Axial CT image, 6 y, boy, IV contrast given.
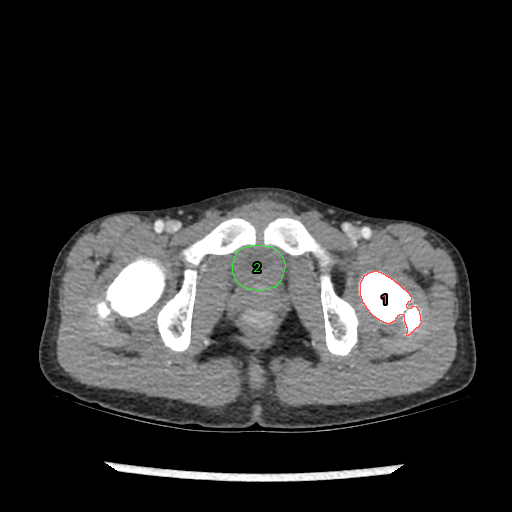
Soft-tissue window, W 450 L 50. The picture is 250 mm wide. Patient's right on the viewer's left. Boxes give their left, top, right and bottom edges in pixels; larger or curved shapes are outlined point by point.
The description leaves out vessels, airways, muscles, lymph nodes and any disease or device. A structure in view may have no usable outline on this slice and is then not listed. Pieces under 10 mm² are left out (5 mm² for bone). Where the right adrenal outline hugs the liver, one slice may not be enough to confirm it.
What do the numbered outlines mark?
1: left proximal femur
2: urinary bladder
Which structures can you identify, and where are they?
| Organ or tissue | Where |
|---|---|
| Urinary bladder | left=232, top=245, right=285, bottom=290 |
| Rectum | left=238, top=307, right=275, bottom=340 |
| Prostate | left=241, top=290, right=274, bottom=306 |
| Right proximal femur | left=96, top=303, right=110, bottom=317; outline (141, 256) (152, 258) (161, 264) (165, 272) (165, 285) (158, 299) (151, 306) (136, 315) (125, 316) (117, 312) (112, 307) (112, 303) (106, 299) (107, 289) (128, 265) |
| Left proximal femur | outline (372, 271) (378, 271) (390, 277) (411, 296) (411, 300) (406, 306) (408, 308) (412, 306) (417, 307) (421, 323) (410, 334) (406, 335) (407, 328) (402, 314) (398, 315) (394, 321) (386, 323) (373, 316) (362, 302) (360, 282) (364, 275) |
| Other bones | left=157, top=270, right=196, bottom=351; outline (233, 218) (245, 220) (253, 226) (255, 230) (255, 243) (253, 245) (242, 245) (227, 254) (206, 253) (197, 264) (186, 259) (184, 253) (185, 250) (203, 239) (221, 223); outline (278, 218) (290, 218) (297, 220) (323, 251) (327, 261) (324, 263) (326, 260) (321, 255) (318, 255) (311, 250) (293, 255) (277, 245) (264, 243) (264, 230) (270, 223); left=321, top=276, right=358, bottom=355 |
| Skin surface | outline (246, 188) (289, 190) (352, 212) (420, 224) (447, 239) (463, 262) (469, 284) (475, 365) (466, 385) (451, 395) (387, 417) (300, 432) (263, 428) (217, 431) (193, 425) (155, 423) (82, 401) (55, 387) (41, 367) (40, 341) (52, 270) (66, 242) (83, 226) (109, 214) (173, 207) |